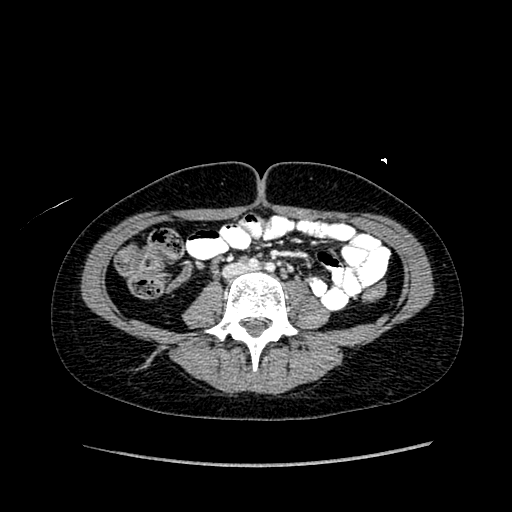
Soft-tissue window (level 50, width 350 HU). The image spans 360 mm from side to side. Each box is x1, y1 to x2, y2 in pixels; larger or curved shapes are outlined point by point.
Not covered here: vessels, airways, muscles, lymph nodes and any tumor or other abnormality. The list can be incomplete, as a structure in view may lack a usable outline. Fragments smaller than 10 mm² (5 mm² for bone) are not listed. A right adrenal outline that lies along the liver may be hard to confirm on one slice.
Axial CT image, girl aged 13, with intravenous and oral contrast.
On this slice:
| Label | Position |
|---|---|
| Small intestine | outline [250, 212, 266, 218, 280, 215, 291, 220, 315, 219, 348, 224, 358, 232, 379, 239, 389, 249, 385, 273, 351, 296, 341, 308, 331, 310, 320, 301, 303, 277, 313, 275, 329, 288, 332, 285, 331, 273, 314, 253, 324, 250, 341, 259, 340, 251, 348, 243, 345, 240, 321, 238, 295, 230, 273, 239, 252, 241, 246, 248, 231, 248, 205, 260, 196, 259, 187, 252, 186, 240, 195, 230, 217, 230, 224, 224, 236, 223]; 37.0 cm² |
| Large intestine | outline [156, 228, 172, 229, 183, 243, 183, 256, 165, 269, 170, 276, 174, 278, 186, 264, 191, 265, 192, 273, 186, 281, 169, 293, 154, 299, 143, 299, 131, 292, 126, 280, 117, 272, 113, 257, 128, 242, 134, 241, 139, 246, 143, 246, 149, 233]; x1=360 y1=280 x2=386 y2=304; 20.3 cm² |
| Bones | outline [249, 274, 264, 274, 279, 282, 284, 294, 287, 320, 296, 330, 290, 335, 283, 333, 275, 341, 267, 341, 261, 349, 255, 370, 252, 367, 250, 349, 243, 340, 234, 339, 229, 332, 221, 339, 207, 331, 222, 320, 228, 299, 227, 294, 234, 281, 240, 276] with a hole [248, 316, 265, 316, 273, 323, 259, 337, 253, 338, 238, 323, 241, 318] |
| Skin surface | outline [214, 162, 241, 162, 258, 170, 281, 162, 315, 162, 335, 166, 370, 180, 423, 217, 449, 253, 463, 302, 461, 342, 444, 375, 422, 392, 397, 403, 295, 421, 165, 415, 111, 399, 79, 382, 58, 355, 50, 322, 54, 284, 66, 253, 79, 234, 119, 200, 172, 172] |